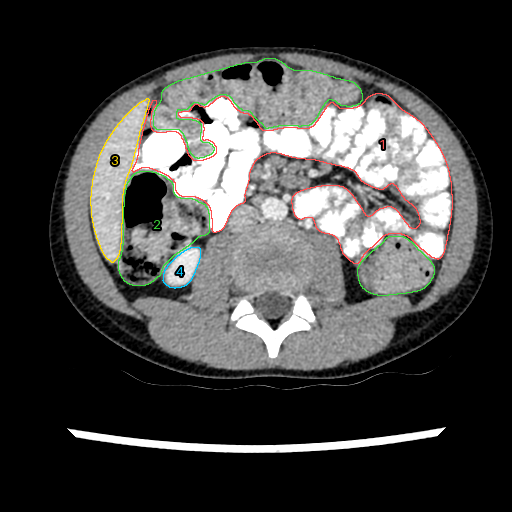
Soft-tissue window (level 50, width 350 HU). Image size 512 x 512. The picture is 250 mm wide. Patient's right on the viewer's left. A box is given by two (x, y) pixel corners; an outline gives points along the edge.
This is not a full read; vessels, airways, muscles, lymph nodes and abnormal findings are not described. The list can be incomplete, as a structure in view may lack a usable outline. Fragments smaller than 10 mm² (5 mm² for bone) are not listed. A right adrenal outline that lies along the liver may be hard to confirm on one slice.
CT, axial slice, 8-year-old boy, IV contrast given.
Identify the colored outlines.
1: small intestine
2: large intestine
3: liver
4: right kidney
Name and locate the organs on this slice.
- Liver: outline (146, 98) (149, 99) (147, 109) (123, 189) (120, 250) (117, 258) (111, 262) (103, 254) (93, 227) (90, 205) (92, 179) (106, 140) (122, 118)
- Small intestine: outline (375, 93) (388, 95) (419, 120) (445, 158) (451, 181) (452, 209) (445, 249) (438, 259) (427, 254) (406, 235) (389, 233) (358, 263) (353, 263) (342, 253) (338, 240) (319, 231) (311, 217) (299, 219) (294, 215) (291, 199) (296, 192) (321, 185) (339, 185) (353, 195) (368, 216) (379, 208) (391, 206) (410, 227) (415, 228) (419, 224) (416, 209) (395, 185) (391, 183) (383, 189) (372, 187) (347, 167) (267, 153) (258, 158) (250, 170) (245, 201) (231, 211) (224, 227) (216, 232) (211, 229) (211, 211) (203, 200) (179, 195) (173, 180) (159, 171) (148, 167) (131, 170) (152, 100) (156, 100) (156, 104) (151, 112) (151, 128) (157, 132) (178, 132) (188, 154) (194, 160) (202, 160) (212, 156) (216, 147) (211, 141) (202, 139) (204, 128) (199, 119) (178, 115) (194, 104) (204, 107) (225, 96) (238, 110) (251, 115) (263, 130) (308, 128) (330, 102) (340, 108) (352, 108)
- Large intestine: outline (139, 171) (161, 174) (172, 182) (178, 197) (192, 198) (205, 204) (209, 213) (209, 232) (175, 254) (153, 281) (132, 285) (121, 277) (118, 260) (123, 243) (126, 184); outline (264, 58) (275, 58) (294, 70) (312, 70) (352, 81) (360, 88) (362, 100) (356, 105) (346, 106) (329, 99) (309, 125) (268, 128) (249, 111) (239, 108) (228, 95) (220, 94) (204, 105) (194, 102) (187, 109) (178, 109) (176, 117) (198, 121) (201, 124) (200, 139) (214, 147) (211, 154) (199, 158) (190, 153) (178, 129) (156, 129) (153, 126) (154, 110) (162, 90) (168, 85); outline (388, 236) (407, 238) (431, 261) (434, 266) (434, 274) (424, 288) (388, 295) (373, 294) (362, 288) (358, 280) (357, 268) (360, 262)
- Right kidney: (162, 247)-(200, 288)
- Skeleton: outline (300, 296) (303, 296) (309, 304) (314, 320) (308, 323) (310, 326) (309, 329) (298, 330) (288, 334) (279, 345) (275, 357) (269, 356) (265, 342) (257, 334) (239, 328) (236, 325) (238, 321) (231, 318) (240, 301) (246, 300) (252, 307) (252, 312) (272, 330) (276, 330) (291, 317) (295, 301)
- Outer skin contour: outline (286, 46) (328, 49) (372, 64) (416, 87) (446, 113) (469, 144) (487, 187) (492, 237) (485, 274) (469, 305) (445, 330) (406, 355) (365, 373) (339, 379) (205, 379) (171, 371) (108, 339) (84, 319) (65, 294) (52, 261) (49, 233) (52, 195) (60, 166) (74, 136) (94, 109) (135, 77) (167, 62) (200, 52)